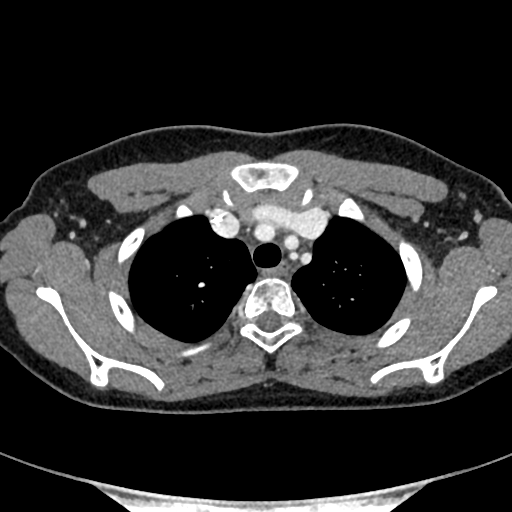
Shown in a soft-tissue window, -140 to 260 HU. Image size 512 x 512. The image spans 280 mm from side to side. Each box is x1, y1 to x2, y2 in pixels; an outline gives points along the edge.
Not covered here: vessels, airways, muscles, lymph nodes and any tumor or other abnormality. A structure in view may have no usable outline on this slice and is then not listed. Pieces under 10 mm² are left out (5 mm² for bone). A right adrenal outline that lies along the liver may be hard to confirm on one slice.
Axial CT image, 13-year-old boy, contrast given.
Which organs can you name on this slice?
Right lung, spinal canal, esophagus and left lung.
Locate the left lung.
Outline [334, 218, 353, 220, 379, 237, 395, 252, 403, 266, 405, 284, 397, 303, 388, 318, 367, 333, 346, 333, 318, 322, 292, 287, 292, 278, 311, 262, 315, 242].
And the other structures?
Right lung: outline [194, 216, 204, 218, 216, 236, 242, 242, 255, 277, 245, 285, 215, 330, 195, 341, 184, 341, 157, 329, 138, 312, 130, 292, 130, 271, 140, 249, 153, 236, 175, 222]
Spinal canal: x1=257 y1=310 x2=280 y2=332
Esophagus: x1=260 y1=260 x2=290 y2=277
Bones: outline [39, 287, 50, 287, 57, 292, 70, 325, 95, 352, 107, 358, 148, 369, 163, 382, 162, 388, 158, 389, 147, 378, 134, 371, 115, 366, 108, 369, 107, 383, 105, 385, 100, 386, 93, 383, 90, 379, 91, 368, 85, 353, 70, 332, 61, 314, 53, 305, 37, 295, 36, 290]; outline [110, 292, 113, 292, 120, 296, 129, 308, 133, 318, 133, 327, 131, 331, 126, 329, 115, 316, 109, 299]; outline [139, 228, 143, 229, 144, 232, 139, 245, 129, 256, 122, 261, 119, 261, 118, 255, 122, 243, 132, 232]; x1=177 y1=205 x2=191 y2=216; x1=184 y1=346 x2=205 y2=355; x1=223 y1=191 x2=231 y2=205; x1=231 y1=163 x2=297 y2=192; outline [248, 323, 252, 323, 263, 332, 268, 333, 278, 330, 287, 323, 294, 323, 298, 325, 301, 328, 301, 330, 287, 339, 274, 350, 269, 352, 253, 340, 241, 334, 240, 330]; x1=244 y1=278 x2=294 y2=318; x1=302 y1=189 x2=312 y2=204; x1=339 y1=198 x2=363 y2=219; outline [486, 286, 493, 286, 496, 289, 496, 293, 479, 307, 468, 328, 447, 354, 442, 366, 443, 376, 441, 379, 436, 382, 429, 382, 424, 378, 423, 372, 420, 368, 408, 367, 394, 370, 382, 376, 376, 382, 372, 382, 371, 377, 382, 368, 399, 362, 424, 358, 444, 348, 457, 335, 466, 322, 478, 290]; outline [405, 318, 409, 319, 409, 325, 404, 333, 392, 344, 380, 347, 378, 343, 387, 330, 395, 323]; outline [402, 242, 409, 245, 415, 251, 419, 258, 421, 265, 421, 281, 416, 290, 412, 286, 400, 255, 399, 247]
Skin surface: outline [334, 122, 373, 126, 410, 138, 478, 172, 510, 196, 510, 371, 452, 399, 417, 407, 170, 415, 101, 409, 75, 401, 1, 351, 0, 220, 22, 201, 35, 181, 49, 168, 123, 136, 162, 126, 207, 124, 269, 133]